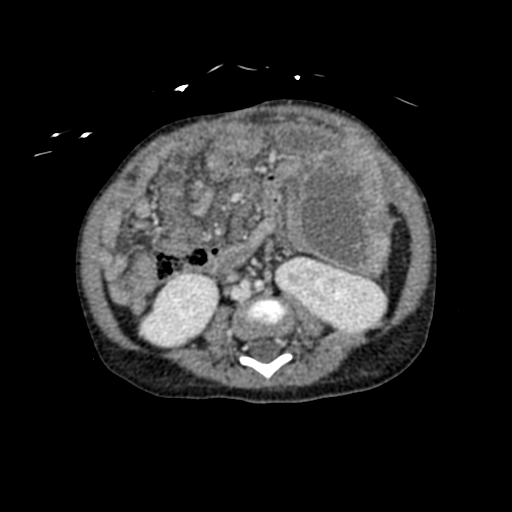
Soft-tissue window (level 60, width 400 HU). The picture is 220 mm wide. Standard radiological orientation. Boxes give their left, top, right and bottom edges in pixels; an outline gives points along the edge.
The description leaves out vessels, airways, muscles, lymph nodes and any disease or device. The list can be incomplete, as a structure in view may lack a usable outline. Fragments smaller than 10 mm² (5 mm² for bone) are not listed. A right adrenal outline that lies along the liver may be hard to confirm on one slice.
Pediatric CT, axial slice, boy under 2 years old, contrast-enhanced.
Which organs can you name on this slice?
Liver, spleen, small intestine, large intestine, right kidney and left kidney.
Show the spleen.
Outline (288, 122) (320, 126) (341, 134) (381, 170) (391, 196) (390, 240) (387, 262) (377, 277) (371, 278) (332, 265) (312, 253) (300, 226) (300, 207) (312, 159) (280, 141) (277, 128).
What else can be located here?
Liver: left=137, top=254, right=153, bottom=292
Small intestine: left=114, top=253, right=128, bottom=273; left=120, top=191, right=151, bottom=237; outline (253, 122) (278, 122) (275, 135) (279, 142) (276, 143) (265, 132) (261, 150) (248, 160) (255, 178) (265, 178) (281, 160) (294, 159) (296, 153) (310, 160) (305, 183) (296, 177) (285, 185) (285, 233) (294, 253) (285, 254) (276, 245) (275, 235) (270, 233) (242, 265) (218, 281) (198, 271) (185, 271) (156, 287) (150, 258) (147, 253) (139, 253) (135, 257) (135, 268) (147, 304) (141, 315) (133, 315) (126, 305) (130, 292) (124, 277) (132, 268) (136, 252) (152, 250) (162, 232) (161, 189) (154, 180) (159, 165) (175, 155) (199, 153) (212, 139) (224, 134) (248, 136) (253, 131) with a hole (236, 190) (243, 191) (247, 200) (232, 210) (225, 234) (220, 238) (211, 236) (204, 224) (215, 196)
Large intestine: outline (224, 120) (248, 122) (252, 125) (252, 130) (248, 134) (221, 133) (212, 137) (200, 151) (182, 152) (166, 157) (158, 164) (149, 183) (128, 202) (117, 229) (112, 265) (123, 279) (129, 297) (125, 303) (117, 303) (110, 294) (98, 253) (102, 223) (112, 201) (153, 149) (169, 140); outline (296, 179) (300, 180) (304, 186) (298, 205) (298, 223) (301, 237) (308, 246) (310, 253) (305, 253) (297, 250) (293, 246) (288, 237) (286, 192) (289, 182)
Right kidney: outline (187, 273) (207, 276) (217, 286) (218, 300) (207, 325) (187, 344) (180, 347) (162, 348) (144, 341) (137, 331) (140, 320) (152, 310) (160, 290) (174, 278)
Left kidney: outline (295, 256) (311, 258) (374, 282) (387, 298) (380, 320) (369, 330) (358, 333) (338, 329) (315, 316) (275, 282) (276, 270)
Bones: left=240, top=353, right=291, bottom=377; left=250, top=300, right=283, bottom=322
Skin surface: outline (284, 98) (323, 102) (361, 119) (394, 152) (423, 192) (435, 231) (437, 273) (433, 314) (422, 349) (402, 372) (383, 384) (356, 393) (302, 402) (169, 398) (132, 385) (111, 371) (100, 358) (80, 306) (75, 251) (86, 210) (126, 155) (156, 129) (189, 116)